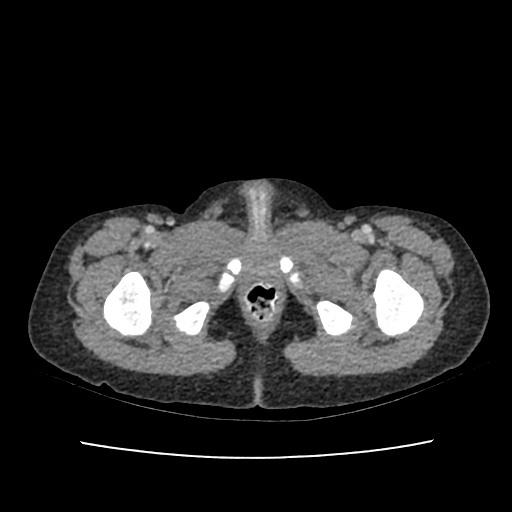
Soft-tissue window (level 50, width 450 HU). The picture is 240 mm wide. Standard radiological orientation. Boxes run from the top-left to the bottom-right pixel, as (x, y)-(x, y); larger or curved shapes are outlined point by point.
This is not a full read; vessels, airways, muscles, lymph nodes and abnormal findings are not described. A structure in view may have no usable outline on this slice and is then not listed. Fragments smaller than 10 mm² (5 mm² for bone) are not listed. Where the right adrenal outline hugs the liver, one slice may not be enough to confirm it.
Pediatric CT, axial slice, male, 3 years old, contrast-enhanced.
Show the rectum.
Outline (254, 278) (272, 280) (276, 282) (283, 291) (281, 308) (275, 324) (271, 330) (266, 332) (258, 331) (247, 323) (238, 301) (238, 287) (242, 283).
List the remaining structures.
Right proximal femur: outline (131, 271) (136, 271) (142, 276) (150, 291) (151, 317) (149, 326) (137, 335) (121, 333) (109, 323) (103, 313) (103, 305) (106, 297) (123, 276)
Left proximal femur: outline (385, 269) (392, 270) (400, 275) (422, 299) (422, 310) (416, 322) (409, 328) (395, 334) (384, 332) (375, 314) (374, 289) (376, 280) (380, 272)
Other bones: outline (200, 301) (204, 301) (208, 305) (208, 310) (200, 330) (195, 334) (188, 334) (184, 331) (181, 331) (177, 327) (174, 317) (191, 305); (219, 273)-(233, 290); (227, 259)-(241, 274); (280, 257)-(292, 272); (290, 273)-(298, 282); outline (321, 301) (331, 302) (349, 313) (352, 317) (350, 323) (351, 326) (343, 333) (337, 335) (329, 334) (324, 329) (316, 307) (317, 304)
Outer skin contour: outline (256, 178) (297, 182) (339, 207) (404, 208) (433, 215) (451, 225) (475, 256) (489, 298) (484, 331) (468, 357) (429, 381) (370, 401) (321, 409) (234, 410) (131, 397) (78, 379) (39, 354) (30, 338) (30, 309) (50, 255) (71, 226) (90, 215) (127, 206) (180, 208) (219, 184)